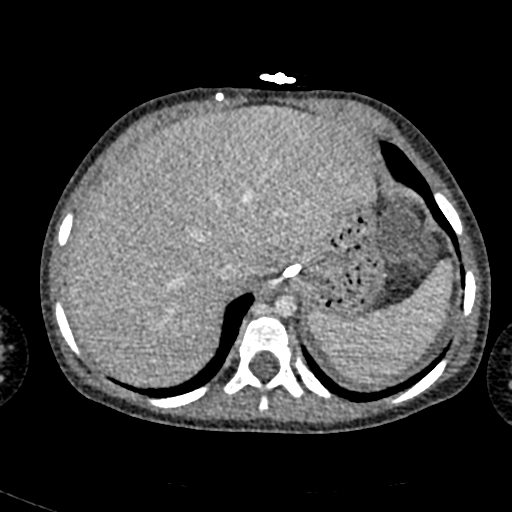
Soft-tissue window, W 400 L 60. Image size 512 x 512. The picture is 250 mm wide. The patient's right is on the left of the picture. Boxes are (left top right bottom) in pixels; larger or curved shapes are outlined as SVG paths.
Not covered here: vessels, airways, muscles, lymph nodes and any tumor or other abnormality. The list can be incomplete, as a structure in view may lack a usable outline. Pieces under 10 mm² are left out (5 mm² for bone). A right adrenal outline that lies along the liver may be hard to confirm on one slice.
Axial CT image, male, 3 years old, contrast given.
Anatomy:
Liver: outline M257 106L305 112L349 132L367 153L376 183V199L373 201L358 193L341 196L334 203L325 231L317 241L303 249L271 252L252 278L232 288L223 307L215 348L192 375L160 386L137 385L114 377L88 355L76 334L68 308L70 252L88 206L113 172L137 148L163 130L195 118Z. Right lung: outline M246 294L252 296L251 302L241 318V321L237 327V334L225 358L214 374L202 385L187 391L172 395L151 394L150 391H172L176 388L185 387L210 363L220 347L227 308L235 300Z. Spinal canal at (250 351 278 379). Esophagus: (268 253 309 284). Stomach at outline M352 195L365 199L375 214V237L383 261L384 280L368 308L355 315L344 316L309 305L303 293L311 273L309 249L325 235L338 201Z. Left lung at outline M307 354L323 373L339 387L351 392L366 394L381 392L402 384L424 371L428 367H430L417 380L393 393L367 401H353L347 397L332 392L322 383L309 365L306 355Z; outline M383 143L390 144L398 148L422 176L429 187L437 207L450 227L453 240L434 218L422 196L414 189L393 176L382 152Z. The spleen is at outline M443 259H448L451 264V290L443 321L427 348L410 365L386 379L357 382L345 377L310 330L307 323L309 313L319 311L352 319L394 305L409 297Z. Large intestine at outline M388 192H399L411 198L412 212L437 242V255L433 265L427 271L415 272L409 268L406 262H392L382 252L378 240V223L386 211L384 196Z. Bones at (56 306 77 350); (58 216 71 243); outline M201 388L204 391L198 398L183 405L175 407H161L154 403L155 400L179 396Z; outline M261 317L275 319L285 330L287 346L290 352L289 366L301 389V394L298 396L293 395L281 384L272 387L268 385L279 371L280 362L267 349L257 351L247 365L258 380L259 385L246 384L232 393H228L225 390L226 385L238 370L240 347L246 329L252 321Z; (260 399 267 408); outline M298 360L327 391V396L319 395L311 390L305 384L296 366V362Z; outline M442 362L444 364L443 370L440 375L430 385L412 397L399 401L397 400L399 397L412 388Z; outline M439 194L448 201L457 214L461 224V230L459 232H457L454 229L440 208L436 199V196Z; (464 273 475 313). The skin surface is at (1 308 29 401); outline M210 86H246L291 93L305 88H321L362 94L396 110L429 141L461 189L481 233L491 280V320L498 328L510 326V421L496 410L486 388L477 380L448 399L396 421L365 429L339 433L206 431L155 423L117 411L83 395L66 378L50 348L40 307V258L58 199L88 151L127 112L166 94Z.